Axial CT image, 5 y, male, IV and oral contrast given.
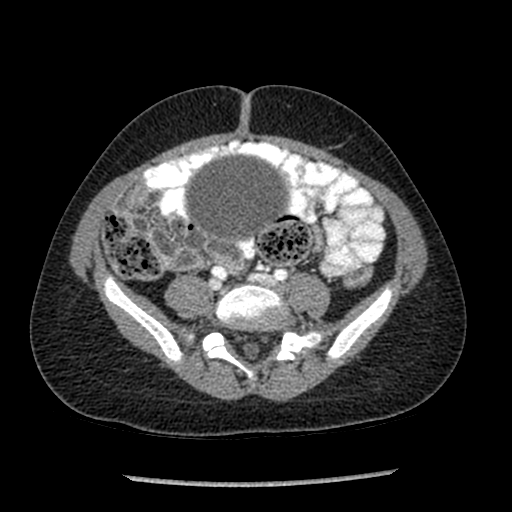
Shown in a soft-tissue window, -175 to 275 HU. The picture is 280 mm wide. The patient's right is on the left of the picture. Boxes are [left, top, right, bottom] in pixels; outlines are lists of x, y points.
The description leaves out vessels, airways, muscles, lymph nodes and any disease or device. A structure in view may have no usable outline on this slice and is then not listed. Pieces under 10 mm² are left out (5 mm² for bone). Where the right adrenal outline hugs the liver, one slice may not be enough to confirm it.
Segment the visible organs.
[{"structure": "small bowel", "location": ["outline 232,140 281,146 311,160 340,168 357,179 385,212 382,223 385,243 378,260 350,273 324,276 319,267 327,250 324,225 320,218 311,222 289,212 293,195 287,173 265,155 228,151 206,159 189,175 183,187 182,207 189,223 214,240 241,242 252,239 254,258 246,271 235,276 223,264 203,263 191,269 166,270 161,277 147,281 114,274 104,255 100,232 104,214 117,194 135,176 149,168"]},
{"structure": "bladder", "location": ["outline 231,153 253,154 269,161 283,173 290,190 290,202 284,212 253,235 239,240 208,235 190,220 184,205 186,187 196,170 215,157"]},
{"structure": "large bowel", "location": ["outline 287,216 297,218 306,224 316,225 322,234 324,247 319,253 309,254 298,263 285,266 271,265 259,255 257,239 267,226", "[343, 268, 373, 288]"]},
{"structure": "bone", "location": ["outline 110,277 125,296 149,316 160,323 169,332 181,353 179,359 170,359 165,354 155,337 143,325 122,307 110,301 106,295 105,290 106,280", "outline 214,332 219,333 223,337 223,345 226,351 247,370 251,371 253,375 252,378 250,378 242,368 226,359 208,356 207,352 203,348 203,340 206,336", "[216, 285, 279, 319]", "outline 289,332 294,333 300,337 306,336 310,333 315,333 320,335 320,339 310,347 303,346 298,352 292,351 291,353 294,356 293,359 279,360 277,358 277,355 281,350 282,339 284,335", "outline 387,289 391,293 391,295 387,307 381,315 367,326 349,348 340,356 333,358 329,355 328,352 340,333 364,312"]},
{"structure": "body surface (skin)", "location": ["outline 214,85 242,89 288,85 329,96 357,113 380,135 414,183 453,259 466,315 464,343 455,367 439,389 417,407 386,419 315,433 244,433 190,439 152,435 84,416 66,406 44,381 32,352 30,314 48,248 71,198 105,148 137,115 173,94"]}]